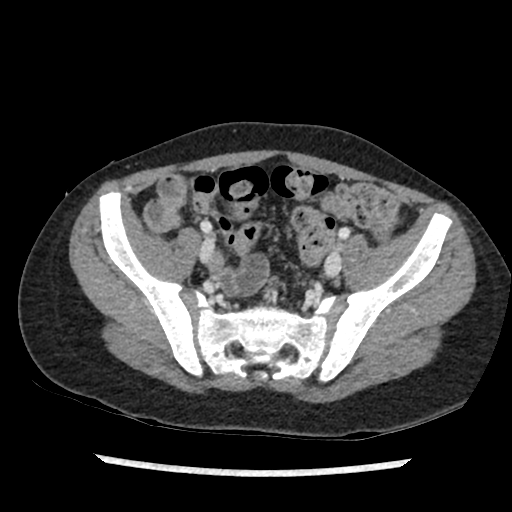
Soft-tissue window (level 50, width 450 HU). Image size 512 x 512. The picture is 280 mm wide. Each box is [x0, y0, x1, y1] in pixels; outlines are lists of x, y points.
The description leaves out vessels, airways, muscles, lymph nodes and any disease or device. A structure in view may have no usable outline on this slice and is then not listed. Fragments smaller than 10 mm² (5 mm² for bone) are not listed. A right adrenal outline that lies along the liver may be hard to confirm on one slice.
CT, axial slice, 9-year-old boy, with intravenous contrast.
On this slice:
| Organ or tissue | Where |
|---|---|
| Small intestine | outline 172,172 213,174 213,198 224,215 237,224 259,219 265,223 254,248 266,253 272,273 255,295 245,298 229,296 209,274 207,267 218,242 217,227 211,215 199,213 187,204 181,212 179,226 173,231 156,235 146,227 142,219 143,208 157,194 160,178; 21.3 cm² |
| Large intestine | outline 277,163 326,174 333,184 340,181 347,185 373,182 388,189 401,203 391,236 379,243 369,231 340,220 333,249 315,268 306,267 300,260 289,217 298,205 316,208 313,202 288,201 268,190 253,214 238,222 227,212 218,196 217,177 221,171 249,164 263,165 269,171; 29.2 cm² |
| Bones | outline 110,192 120,194 122,223 138,261 151,276 181,287 178,295 190,316 193,346 201,368 198,375 185,369 175,358 146,296 114,263 105,248 101,230 100,197; [196, 292, 208, 307]; outline 333,296 335,298 328,311 317,315 323,317 326,323 324,345 316,366 305,377 273,377 281,370 277,362 286,361 292,365 300,358 298,348 287,341 267,361 250,360 246,348 237,339 226,343 222,351 225,358 245,361 240,366 245,373 243,377 233,371 214,372 202,354 197,336 202,310 210,309 221,315 264,308 310,319 316,315 321,302; outline 435,213 446,216 451,223 433,267 421,281 391,301 378,314 349,362 332,378 321,379 321,365 329,353 336,325 349,305 348,296 371,290 391,277 411,255 |
| Skin surface | outline 228,122 312,124 355,134 443,187 472,212 510,266 510,298 487,363 461,405 440,417 406,429 333,440 277,437 246,431 194,432 128,417 62,389 41,372 22,337 18,293 28,255 57,205 82,180 111,162 182,134 |